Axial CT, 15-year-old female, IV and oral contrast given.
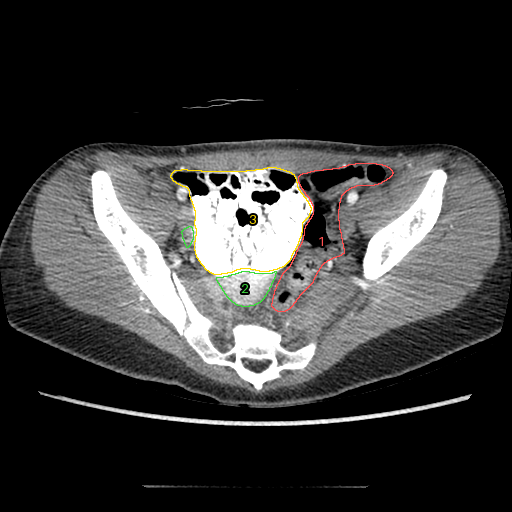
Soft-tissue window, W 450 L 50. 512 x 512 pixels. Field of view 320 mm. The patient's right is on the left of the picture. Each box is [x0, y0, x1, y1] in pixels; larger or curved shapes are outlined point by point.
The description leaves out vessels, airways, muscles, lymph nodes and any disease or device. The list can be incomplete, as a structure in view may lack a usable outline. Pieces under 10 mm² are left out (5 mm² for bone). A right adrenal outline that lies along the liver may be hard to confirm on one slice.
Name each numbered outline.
1: large intestine
2: uterus and cervix
3: small intestine
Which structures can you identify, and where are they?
- Small intestine: outline 267,167 294,174 298,188 311,207 290,260 284,266 269,271 241,268 221,274 209,272 194,250 195,211 189,191 173,181 171,173 181,169 245,171
- Large intestine: outline 355,163 382,164 393,173 381,183 357,185 341,196 338,219 344,253 321,266 313,282 289,309 275,310 271,306 274,290 282,273 290,265 302,241 305,225 313,213 313,206 301,188 298,176
- Uterus and cervix: [181, 226, 193, 247]; [216, 271, 276, 306]
- Bones: outline 100,170 109,175 124,211 156,243 170,272 178,278 196,309 210,321 209,340 221,354 234,346 235,327 254,325 278,334 280,345 289,352 313,344 315,348 307,364 301,369 282,369 277,377 265,381 258,389 232,367 207,363 134,284 119,254 99,228 94,215 92,176 with a hole 243,357 268,358 271,364 257,374 242,365; outline 434,170 442,170 445,173 441,207 435,223 394,266 377,279 368,279 364,274 364,257 370,239 377,231 399,217 415,201
- Skin surface: outline 273,138 379,146 438,143 456,146 474,156 499,183 510,214 510,297 496,333 481,343 405,375 324,401 291,407 241,408 223,405 169,385 110,371 38,341 11,323 1,297 1,234 31,186 61,157 76,148 101,142 175,146